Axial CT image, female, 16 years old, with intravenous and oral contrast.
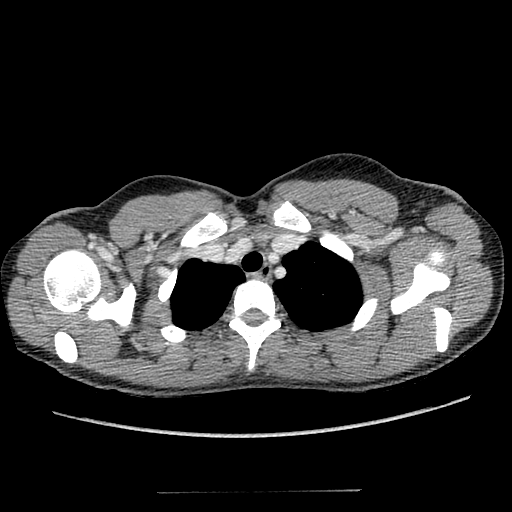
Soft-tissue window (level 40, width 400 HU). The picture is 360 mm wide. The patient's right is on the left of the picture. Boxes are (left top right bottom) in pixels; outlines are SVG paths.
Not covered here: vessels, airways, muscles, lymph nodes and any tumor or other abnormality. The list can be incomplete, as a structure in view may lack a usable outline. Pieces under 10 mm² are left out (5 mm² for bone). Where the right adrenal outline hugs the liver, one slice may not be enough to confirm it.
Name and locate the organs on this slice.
| Label | Position |
|---|---|
| Right breast | outline M150 176H170L181 178L195 182L201 185L203 189L119 199L110 198L113 194L126 185L136 180Z; area 6.6 cm² |
| Right lung | outline M191 260L234 266L243 275L242 280L232 289L217 318L203 327L196 328L177 324L172 305V294L179 272Z; area 17.1 cm² |
| Vertebral canal | (244 308 264 327) |
| Esophagus | (258 263 271 279) |
| Left lung | outline M308 243L317 244L338 256L355 273L361 300L355 314L345 323L320 329L303 327L292 319L274 289L275 283L287 274L284 257Z; area 26.9 cm² |
| Left breast | outline M333 153H354L379 162L410 186L412 189L411 195L401 197L375 185L354 179H306L291 175L288 172L311 160Z; area 13.1 cm² |
| Bone | outline M72 250L85 254L93 261L99 274L100 287L91 300L80 302L81 307L77 311L61 312L45 294L44 272L48 264L56 256Z; (54 331 77 362); outline M130 284L133 286L136 294L132 309V316L130 322L127 325L123 326L115 320L109 318L101 320H94L89 318L88 312L90 307L101 297L108 303H112L121 297L124 290Z; outline M176 271V280L171 292L164 301H161L158 297V290L160 286L164 282H166Z; (161 325 184 342); outline M210 212L215 214L225 222L227 227L226 230L221 235L209 239L207 241L198 243L196 245H183L182 238L186 232Z; outline M251 280L268 286L271 289L275 307L272 317L279 321L280 326L261 342L255 355L254 365L250 368L248 366L249 348L247 342L237 331L230 327L229 323L234 318H239L247 326L255 328L268 321L271 317L257 307H250L239 315L235 313L234 297L238 287Z; (273 201 310 232); outline M324 236L333 238L344 244L350 251L352 258L348 259L322 245L320 239Z; outline M371 299H374L376 301V306L371 317L363 327L356 330L353 329L356 316L360 308L365 302Z; outline M419 263L429 269L444 274L449 279V284L443 290L432 291L418 304L400 313H394L391 309V301L405 293L409 289L413 281L414 268Z; (432 253 440 261); (434 307 452 351) |
| Body surface (skin) | outline M337 153L366 156L405 178L449 188L495 231L503 254L501 306L483 339L454 362L423 377L357 393L252 387L212 395L140 397L99 389L65 377L28 356L18 346L1 295V260L17 241L45 218L61 210L97 204L130 182L154 175L188 178L246 195L310 160Z |